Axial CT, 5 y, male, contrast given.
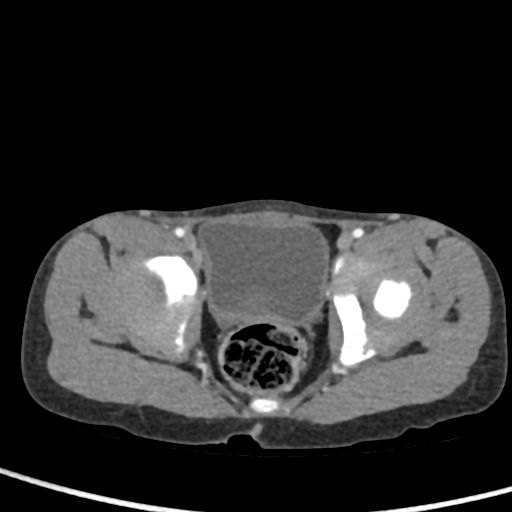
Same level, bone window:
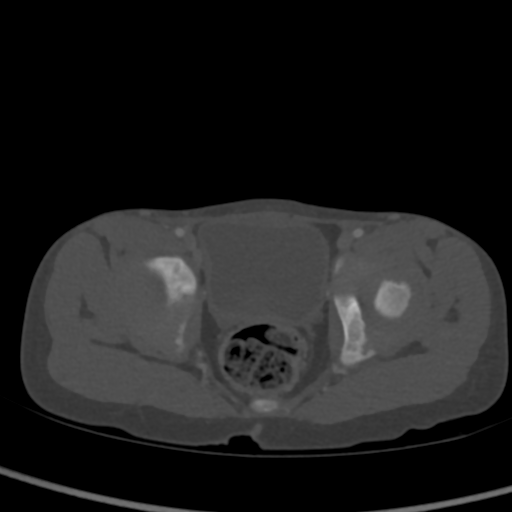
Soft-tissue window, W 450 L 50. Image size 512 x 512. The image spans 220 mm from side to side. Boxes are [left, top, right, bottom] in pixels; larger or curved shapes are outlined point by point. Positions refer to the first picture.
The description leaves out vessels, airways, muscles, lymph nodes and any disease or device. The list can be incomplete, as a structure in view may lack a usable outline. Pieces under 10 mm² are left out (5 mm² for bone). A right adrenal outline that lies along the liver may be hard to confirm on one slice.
On this slice:
Urinary bladder: outline 220,220 305,224 314,228 322,236 327,254 325,283 317,310 300,321 274,314 240,315 214,311 209,301 207,262 199,229 208,222; about 20.4 cm² on this slice. Rectum at outline 251,320 284,323 299,334 303,350 302,369 299,380 289,391 273,396 251,395 234,389 223,377 217,359 220,343 233,327; about 10.1 cm² on this slice. Left femoral head at [374, 280, 410, 317]; about 2.0 cm² on this slice. Other bones at [145, 256, 196, 305]; [175, 322, 185, 349]; [253, 399, 276, 411]; outline 346,294 353,294 355,296 361,310 361,317 365,324 364,331 367,339 363,345 363,353 365,354 370,349 374,352 369,357 350,365 344,364 340,359 344,342 344,334 342,323 334,303 334,296; [335, 261, 341, 271]. Outer skin contour at outline 253,199 288,200 360,212 414,214 445,224 473,241 492,262 510,307 510,316 507,315 510,376 499,395 478,412 384,441 332,449 296,450 270,449 245,439 214,445 155,441 62,417 34,399 21,368 24,315 35,274 48,251 62,236 92,218 115,211 184,210.